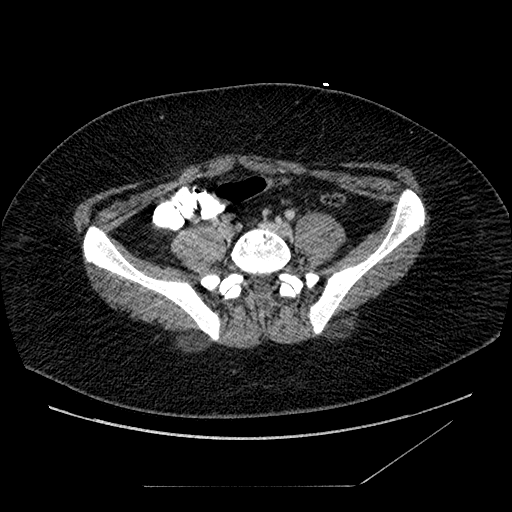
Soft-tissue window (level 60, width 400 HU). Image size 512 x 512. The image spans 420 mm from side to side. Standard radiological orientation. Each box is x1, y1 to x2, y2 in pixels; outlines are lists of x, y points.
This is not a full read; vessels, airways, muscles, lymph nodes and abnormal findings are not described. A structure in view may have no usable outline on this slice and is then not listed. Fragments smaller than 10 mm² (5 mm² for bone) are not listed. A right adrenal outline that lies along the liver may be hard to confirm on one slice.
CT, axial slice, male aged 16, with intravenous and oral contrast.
Anatomy:
Small intestine: outline [185, 184, 196, 184, 208, 189, 224, 204, 224, 206, 218, 212, 206, 218, 202, 217, 198, 209, 193, 206, 187, 209, 186, 212, 188, 218, 185, 224, 181, 227, 170, 230, 158, 227, 153, 220, 155, 210, 166, 203, 176, 190]. Large intestine: x1=214 y1=173 x2=285 y2=205; x1=321 y1=192 x2=347 y2=208. The bones are at outline [92, 227, 100, 230, 124, 259, 146, 276, 156, 280, 187, 283, 217, 316, 219, 321, 217, 337, 212, 338, 199, 327, 182, 307, 161, 293, 89, 261, 84, 254, 84, 239]; x1=201 y1=274 x2=242 y2=298; x1=232 y1=229 x2=289 y2=273; x1=280 y1=274 x2=302 y2=296; x1=306 y1=273 x2=317 y2=286; outline [408, 190, 413, 192, 421, 202, 423, 223, 370, 267, 349, 288, 323, 328, 316, 332, 310, 320, 310, 309, 322, 296, 329, 279, 337, 272, 356, 266, 366, 260, 381, 245, 390, 230, 400, 198]. Skin surface at outline [261, 82, 324, 86, 376, 102, 437, 134, 480, 170, 500, 197, 510, 220, 510, 290, 496, 337, 466, 359, 384, 397, 331, 411, 264, 419, 196, 421, 145, 415, 95, 401, 33, 373, 26, 366, 12, 332, 2, 296, 0, 271, 1, 223, 29, 175, 73, 132, 114, 108, 163, 94].